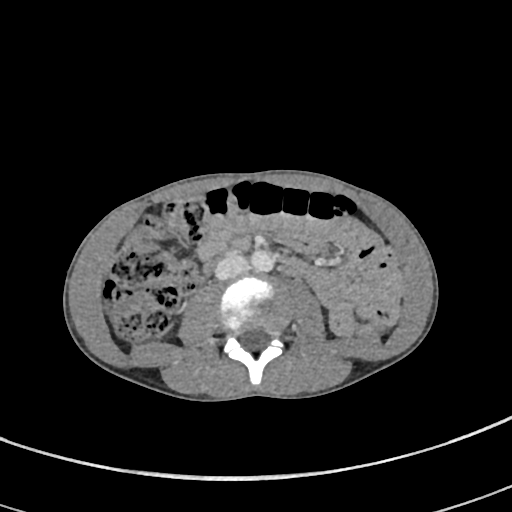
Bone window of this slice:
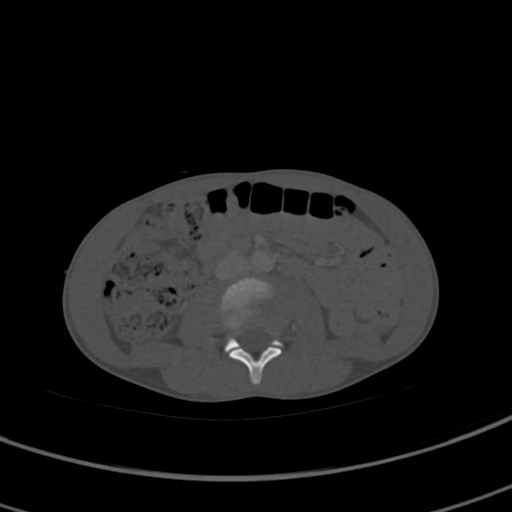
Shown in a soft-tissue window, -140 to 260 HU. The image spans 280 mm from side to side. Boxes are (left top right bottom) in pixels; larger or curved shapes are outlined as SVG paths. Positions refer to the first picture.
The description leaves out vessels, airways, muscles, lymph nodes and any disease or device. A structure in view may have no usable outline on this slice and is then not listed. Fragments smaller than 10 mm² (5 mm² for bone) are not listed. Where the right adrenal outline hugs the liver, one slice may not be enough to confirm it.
Transverse CT slice, 8-year-old boy, contrast given.
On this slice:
Small intestine: outline M229 214L254 217L283 215L322 222L344 218L359 221L374 230L397 254L404 279L401 307L387 303L375 305L368 318L355 326L353 335L335 334L329 326L326 307L314 291L303 281L280 273L279 263L292 256L317 266L335 267L346 256V250L338 244L313 253H297L257 233L248 251L228 250L223 253L207 280L196 247L205 238L206 219Z
Large intestine: outline M250 178L342 193L351 197L359 208L351 216L329 220L285 214L255 216L244 212L208 216L204 221L203 239L194 245L185 247L172 239H159L157 243L180 260H195L202 272L203 283L182 300L175 323L165 335L137 344L118 337L102 307V278L111 256L141 216L152 212L160 217L164 202Z; outline M383 305H391L398 309L397 319L390 330L385 334L376 337H364L356 335V327L369 319L371 312L374 308Z
Bones: outline M244 278H255L265 282L269 286V291L263 297L252 298L244 307L245 313H240L231 308L224 309L222 307V298L225 292L231 285Z; outline M231 338L234 339L247 353L256 360L273 341L277 340L281 344L280 353L272 358L264 366L261 373V378L257 383L251 381L250 374L246 365L239 360L232 358L226 352L225 346L228 340Z; (229 317 238 327)
Skin surface: outline M276 170L313 172L372 192L396 206L417 229L435 267L437 308L429 330L410 353L360 381L314 397L278 399L247 396L227 401H193L123 379L103 369L82 352L66 324L62 303L64 282L80 243L109 212L133 198L185 178L206 174L253 177Z